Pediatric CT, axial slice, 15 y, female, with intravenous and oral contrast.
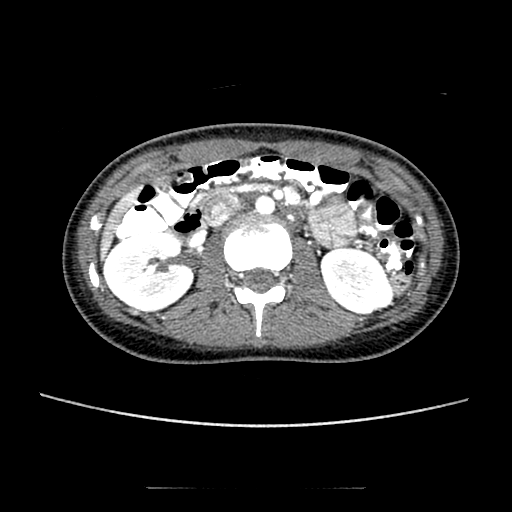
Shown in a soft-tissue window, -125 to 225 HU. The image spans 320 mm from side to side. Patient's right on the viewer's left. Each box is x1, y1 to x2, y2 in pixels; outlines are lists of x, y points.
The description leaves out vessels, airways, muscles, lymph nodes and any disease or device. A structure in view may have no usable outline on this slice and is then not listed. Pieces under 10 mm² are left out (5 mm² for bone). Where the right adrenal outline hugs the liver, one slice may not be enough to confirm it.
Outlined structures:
[{"structure": "liver", "location": ["outline [139, 184, 140, 186, 137, 193, 114, 228, 109, 238, 107, 250, 103, 257, 100, 259, 99, 247, 102, 233, 115, 204, 123, 195]"]},
{"structure": "right kidney", "location": ["outline [143, 232, 170, 234, 181, 244, 179, 254, 151, 259, 145, 268, 147, 272, 165, 272, 170, 264, 181, 264, 193, 274, 190, 286, 179, 298, 154, 311, 138, 309, 120, 299, 109, 287, 103, 272, 104, 261, 109, 252, 122, 240]"]},
{"structure": "large bowel", "location": ["outline [255, 154, 287, 156, 349, 170, 396, 202, 410, 217, 417, 239, 416, 269, 407, 291, 398, 296, 380, 249, 357, 233, 356, 213, 347, 200, 329, 195, 308, 209, 304, 189, 298, 183, 284, 179, 249, 176, 221, 182, 200, 193, 164, 229, 141, 230, 125, 237, 117, 234, 144, 185, 165, 191, 170, 187, 173, 175, 185, 168]"]},
{"structure": "gallbladder", "location": ["x1=154 y1=176 x2=169 y2=189"]},
{"structure": "duodenum", "location": ["outline [214, 191, 221, 191, 213, 196, 202, 209, 202, 215, 205, 225, 202, 228, 197, 229, 188, 241, 186, 243, 183, 243, 175, 234, 169, 231, 168, 229, 184, 213, 197, 206, 204, 196]"]},
{"structure": "vertebral canal", "location": ["outline [256, 267, 266, 268, 273, 275, 273, 280, 270, 286, 263, 292, 253, 291, 245, 286, 242, 282, 243, 275, 248, 270]"]},
{"structure": "small bowel", "location": ["outline [329, 197, 340, 198, 351, 208, 354, 220, 354, 238, 349, 246, 337, 245, 325, 247, 319, 243, 314, 236, 310, 226, 308, 213, 320, 206]"]},
{"structure": "left kidney", "location": ["outline [340, 248, 363, 251, 379, 263, 391, 287, 393, 296, 390, 302, 364, 314, 343, 306, 332, 297, 326, 287, 320, 267, 328, 252]"]},
{"structure": "bone", "location": ["x1=90 y1=217 x2=99 y2=229", "x1=90 y1=266 x2=99 y2=285", "outline [264, 224, 278, 224, 287, 233, 291, 245, 289, 262, 278, 270, 264, 267, 254, 267, 241, 271, 233, 269, 224, 256, 226, 239, 238, 228, 243, 227, 247, 231, 252, 229, 260, 231, 263, 229, 262, 226]", "outline [275, 286, 281, 286, 283, 288, 283, 298, 280, 301, 268, 302, 264, 306, 262, 310, 261, 325, 258, 334, 256, 332, 256, 315, 254, 306, 250, 303, 241, 303, 236, 297, 235, 289, 248, 288, 256, 293, 262, 294]"]},
{"structure": "body surface (skin)", "location": ["outline [233, 122, 299, 124, 348, 132, 391, 148, 423, 173, 441, 195, 453, 218, 459, 242, 459, 267, 449, 298, 422, 331, 386, 355, 350, 363, 236, 361, 176, 365, 134, 357, 108, 342, 87, 323, 70, 297, 62, 267, 66, 226, 85, 190, 114, 159, 142, 142, 187, 128]"]}]